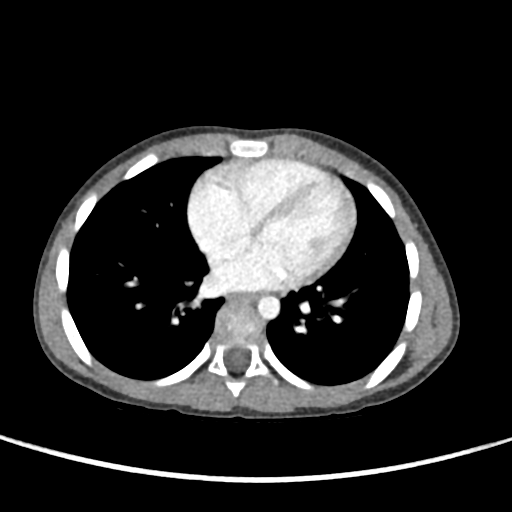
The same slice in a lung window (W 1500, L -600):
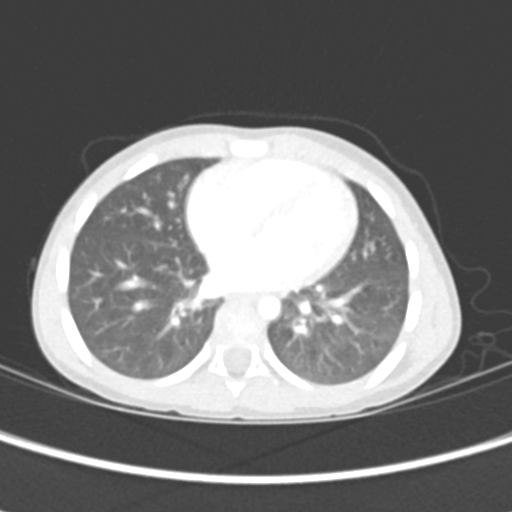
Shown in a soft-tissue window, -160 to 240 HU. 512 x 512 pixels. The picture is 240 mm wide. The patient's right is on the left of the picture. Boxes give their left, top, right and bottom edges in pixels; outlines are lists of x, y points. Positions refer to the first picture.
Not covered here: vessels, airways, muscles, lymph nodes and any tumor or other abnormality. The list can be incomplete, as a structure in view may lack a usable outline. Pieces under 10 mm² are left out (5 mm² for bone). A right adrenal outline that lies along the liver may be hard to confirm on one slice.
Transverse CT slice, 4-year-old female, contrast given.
Anatomy:
Right lung: outline (180, 158) (216, 160) (197, 174) (185, 196) (185, 226) (207, 270) (197, 283) (195, 279) (181, 278) (190, 293) (173, 303) (161, 333) (178, 328) (188, 313) (219, 304) (213, 315) (211, 332) (192, 359) (176, 371) (160, 377) (132, 377) (103, 363) (82, 337) (68, 302) (70, 255) (82, 227) (106, 195) (123, 182) (159, 164) with a hole (134, 274) (145, 285) (123, 290) (120, 283) with a hole (139, 299) (145, 299) (150, 306) (135, 312) (131, 307)
Heart: outline (262, 158) (297, 160) (335, 176) (353, 199) (353, 231) (336, 261) (309, 283) (294, 289) (228, 291) (215, 277) (206, 254) (192, 234) (187, 215) (188, 201) (196, 181) (208, 170) (229, 162)
Esophagus: left=226, top=293, right=260, bottom=306
Vertebral canal: left=227, top=350, right=248, bottom=371
Left lung: outline (349, 182) (362, 186) (371, 195) (391, 221) (403, 246) (407, 263) (407, 306) (391, 348) (372, 369) (349, 381) (318, 383) (295, 373) (278, 358) (268, 338) (268, 326) (282, 314) (283, 301) (304, 288) (311, 288) (318, 296) (315, 303) (323, 312) (316, 314) (307, 297) (298, 299) (295, 305) (299, 314) (291, 321) (294, 338) (307, 337) (309, 327) (315, 322) (330, 320) (337, 326) (350, 323) (346, 314) (350, 310) (347, 304) (361, 287) (357, 285) (338, 297) (328, 298) (326, 287) (320, 282) (346, 254) (358, 227) (358, 206)
Bone: left=56, top=249, right=68, bottom=290; outline (63, 310) (66, 310) (68, 312) (75, 325) (89, 354) (89, 363) (85, 362) (76, 353) (66, 335) (62, 323); left=75, top=196, right=96, bottom=229; left=125, top=154, right=157, bottom=178; outline (206, 344) (209, 346) (210, 351) (208, 357) (186, 378) (166, 385) (157, 384) (157, 382) (167, 378) (187, 366) (203, 350); left=209, top=346, right=226, bottom=375; left=227, top=382, right=244, bottom=396; left=232, top=141, right=266, bottom=157; left=246, top=345, right=267, bottom=376; outline (267, 344) (278, 361) (292, 374) (306, 383) (309, 386) (308, 389) (299, 387) (291, 383) (277, 371) (264, 355) (265, 347); outline (402, 343) (405, 345) (404, 351) (395, 366) (379, 382) (371, 387) (367, 387) (367, 384) (377, 368); left=368, top=183, right=394, bottom=216; left=406, top=242, right=418, bottom=277; left=406, top=292, right=421, bottom=330
Body surface (skin): outline (200, 125) (298, 128) (327, 134) (371, 156) (401, 183) (442, 254) (458, 305) (459, 326) (454, 345) (430, 375) (391, 400) (345, 415) (303, 421) (256, 422) (204, 419) (115, 401) (72, 380) (52, 363) (36, 333) (33, 300) (40, 260) (60, 214) (82, 185) (116, 155) (156, 134)